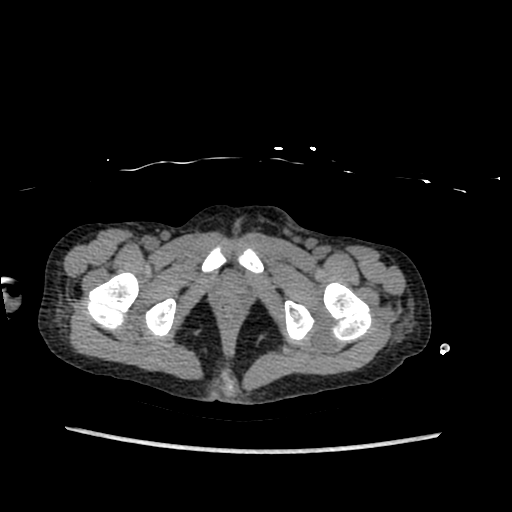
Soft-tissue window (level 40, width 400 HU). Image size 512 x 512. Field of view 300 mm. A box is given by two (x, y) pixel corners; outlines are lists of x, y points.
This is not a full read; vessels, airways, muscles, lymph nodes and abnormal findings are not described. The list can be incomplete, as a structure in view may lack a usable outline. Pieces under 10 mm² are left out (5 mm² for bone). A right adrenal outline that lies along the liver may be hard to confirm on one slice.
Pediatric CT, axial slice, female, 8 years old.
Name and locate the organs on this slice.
Urinary bladder: (222, 268)-(237, 275). The right proximal femur is at (88, 272)-(138, 328); 6.8 cm². Left proximal femur at (324, 282)-(370, 340); 6.5 cm². The other bones are at (146, 299)-(175, 335); (202, 249)-(224, 271); (240, 250)-(263, 271); (285, 301)-(313, 339). The skin surface is at outline (254, 204) (282, 210) (302, 226) (316, 232) (366, 240) (404, 254) (417, 269) (427, 293) (431, 312) (431, 333) (427, 344) (390, 373) (369, 383) (259, 405) (195, 401) (141, 383) (88, 373) (63, 361) (46, 344) (38, 325) (44, 273) (53, 248) (71, 230) (96, 222) (126, 223) (135, 220) (176, 225) (212, 206).